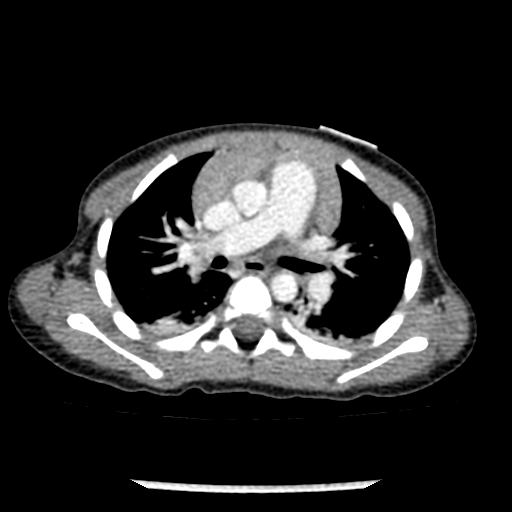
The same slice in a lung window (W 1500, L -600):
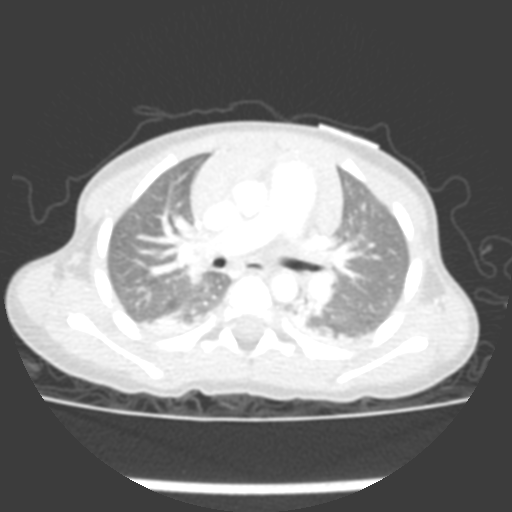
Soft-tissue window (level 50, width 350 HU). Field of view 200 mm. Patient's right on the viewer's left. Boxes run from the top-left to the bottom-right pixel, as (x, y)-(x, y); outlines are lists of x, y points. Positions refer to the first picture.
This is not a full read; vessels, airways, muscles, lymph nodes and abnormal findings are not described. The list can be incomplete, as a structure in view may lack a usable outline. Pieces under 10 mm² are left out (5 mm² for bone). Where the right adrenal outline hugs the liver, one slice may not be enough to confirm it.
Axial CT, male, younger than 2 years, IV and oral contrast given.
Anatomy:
Vertebral canal: (236, 317)-(261, 341). Right lung at outline (197, 153) (207, 154) (207, 159) (194, 183) (193, 223) (184, 233) (179, 258) (193, 276) (212, 262) (219, 262) (231, 283) (216, 307) (190, 323) (173, 319) (154, 323) (135, 321) (118, 302) (107, 274) (106, 254) (114, 223) (160, 174); area 19.0 cm². Left lung: outline (340, 170) (360, 181) (386, 207) (396, 220) (408, 251) (407, 270) (393, 307) (374, 328) (355, 335) (336, 332) (325, 321) (328, 304) (340, 277) (354, 275) (349, 267) (350, 261) (361, 253) (354, 248) (353, 242) (344, 240) (339, 233) (343, 211); area 12.6 cm². Thymus at outline (231, 150) (306, 152) (327, 162) (337, 178) (340, 196) (339, 217) (334, 229) (327, 234) (318, 229) (316, 215) (319, 189) (316, 174) (306, 161) (296, 158) (275, 160) (256, 175) (236, 179) (220, 197) (196, 214) (193, 207) (193, 191) (200, 172) (212, 158); area 6.8 cm². Esophagus: (240, 256)-(269, 274). Bone: outline (77, 313) (84, 315) (111, 342) (140, 359) (152, 364) (162, 373) (161, 376) (153, 378) (140, 365) (113, 349) (100, 338) (88, 332) (73, 328) (68, 323) (67, 319) (71, 314); (95, 270)-(111, 306); (97, 219)-(111, 256); (114, 311)-(139, 338); outline (171, 154) (174, 156) (176, 161) (157, 175) (133, 199) (133, 193) (140, 182) (150, 171); outline (212, 316) (215, 318) (213, 325) (207, 331) (204, 332) (188, 350) (169, 350) (158, 345) (158, 342) (183, 335) (198, 328) (206, 323); (201, 328)-(238, 352); outline (243, 278) (247, 278) (255, 282) (260, 282) (267, 289) (271, 303) (266, 309) (266, 311) (269, 313) (268, 318) (260, 316) (256, 313) (241, 313) (239, 315) (226, 319) (226, 310) (228, 308) (234, 308) (230, 303) (232, 290) (236, 284); (254, 329)-(293, 355); outline (284, 319) (286, 319) (290, 325) (301, 334) (317, 342) (350, 352) (351, 355) (346, 358) (338, 359) (310, 358) (306, 355) (304, 350) (297, 341) (285, 330) (282, 325); outline (416, 336) (424, 337) (427, 341) (427, 345) (422, 350) (398, 354) (379, 365) (351, 377) (343, 382) (338, 381) (338, 378) (343, 374) (365, 366) (381, 358) (405, 341); (342, 159)-(364, 179); (373, 313)-(403, 345); (393, 203)-(413, 238); (405, 259)-(421, 300). Body surface (skin): outline (238, 122) (316, 126) (345, 132) (377, 147) (414, 176) (431, 204) (443, 263) (467, 299) (475, 319) (473, 345) (458, 367) (424, 389) (397, 397) (327, 401) (248, 394) (163, 396) (125, 391) (84, 379) (56, 366) (25, 341) (8, 312) (10, 286) (24, 268) (51, 254) (67, 241) (74, 229) (82, 196) (95, 176) (118, 157) (152, 140) (193, 128).